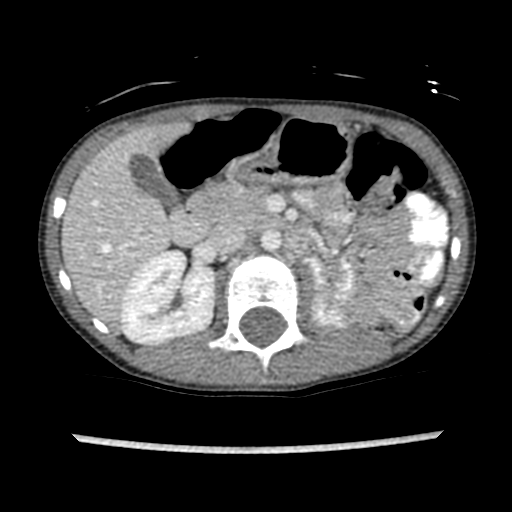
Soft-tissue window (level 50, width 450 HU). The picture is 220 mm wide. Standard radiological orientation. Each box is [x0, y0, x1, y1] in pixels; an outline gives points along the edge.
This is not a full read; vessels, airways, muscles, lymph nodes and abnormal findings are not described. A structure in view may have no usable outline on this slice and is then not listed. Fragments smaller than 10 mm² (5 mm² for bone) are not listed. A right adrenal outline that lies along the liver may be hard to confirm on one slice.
Transverse CT slice, 4-year-old female, with intravenous and oral contrast.
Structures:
Liver: outline 184,121 191,123 190,128 171,140 158,154 134,149 127,156 126,167 132,182 157,199 165,212 170,243 139,261 132,269 121,296 120,333 116,333 86,307 68,274 62,251 68,198 80,173 110,142 144,126
Right kidney: outline 172,249 182,252 188,261 201,262 213,270 212,320 205,329 190,336 155,345 135,343 128,338 122,326 126,287 139,264
Gallbladder: outline 135,152 147,154 154,159 163,177 179,192 180,198 176,203 172,205 166,205 156,196 144,191 135,184 128,169 128,159 130,155
Large intestine: outline 252,106 268,107 285,114 266,151 222,170 192,189 181,189 169,180 161,156 198,119; outline 361,122 390,131 416,151 430,168 429,177 423,186 389,211 375,211 358,204 345,186 345,176 352,157 353,133; [376, 320, 400, 343]
Duodenum: outline 214,180 224,182 240,191 269,213 287,218 310,237 310,247 305,251 290,249 280,227 268,220 257,219 236,220 213,232 190,249 178,245 172,235 176,214 199,187
Spinal canal: [238, 306, 287, 347]
Stomach: outline 291,116 330,117 348,126 351,132 350,153 344,171 333,179 307,184 245,181 240,175 242,166 270,151 284,122
Small intestine: outline 338,179 355,205 381,214 393,212 430,179 437,181 445,192 450,229 443,275 425,312 410,330 385,317 377,317 341,333 318,330 310,322 314,282 301,261 314,248 314,243 309,218 295,205 293,191 298,187
Bones: [53, 197, 65, 217]; [59, 270, 70, 289]; [93, 318, 107, 332]; outline 260,256 279,260 290,270 296,286 295,322 304,338 275,351 265,367 253,351 209,345 226,333 229,319 228,288 235,268 251,257 with a hole 257,305 275,308 288,323 282,335 264,349 249,343 238,328 241,316; [436, 296, 443, 305]; [451, 238, 460, 258]
Skin surface: outline 197,98 235,98 252,103 284,100 359,102 404,114 436,137 467,185 475,217 476,249 466,291 451,317 430,341 391,367 352,379 296,391 208,392 171,387 128,374 101,356 67,323 48,293 38,253 42,203 58,164 86,132 108,118 152,104